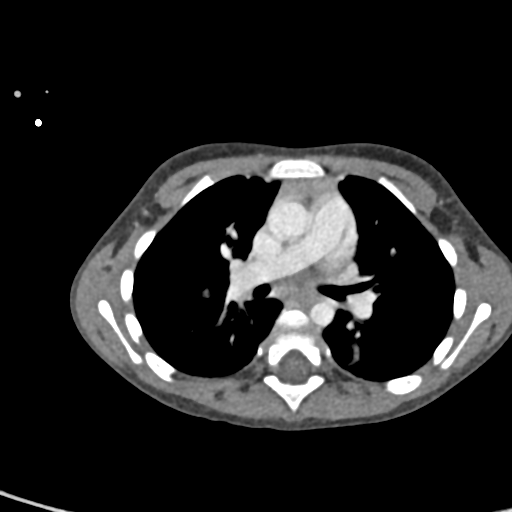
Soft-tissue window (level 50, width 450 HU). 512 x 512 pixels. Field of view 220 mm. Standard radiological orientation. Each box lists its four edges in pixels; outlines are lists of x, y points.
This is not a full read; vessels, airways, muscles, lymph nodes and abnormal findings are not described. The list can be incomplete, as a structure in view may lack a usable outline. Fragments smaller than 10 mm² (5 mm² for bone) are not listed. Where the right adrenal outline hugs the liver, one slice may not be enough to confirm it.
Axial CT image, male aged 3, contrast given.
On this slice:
| Structure | Location |
|---|---|
| Right lung | outline (233, 176) (246, 180) (259, 178) (266, 184) (276, 182) (278, 187) (263, 222) (251, 238) (246, 255) (237, 255) (234, 245) (226, 240) (227, 237) (232, 242) (239, 239) (236, 223) (232, 221) (224, 228) (219, 254) (227, 263) (227, 287) (214, 325) (217, 328) (223, 323) (231, 304) (237, 314) (248, 318) (247, 304) (255, 299) (254, 291) (259, 286) (266, 285) (269, 289) (264, 298) (276, 300) (281, 308) (251, 358) (238, 369) (223, 375) (188, 373) (168, 362) (148, 340) (134, 306) (134, 275) (144, 253) (170, 221) (201, 192) |
| Heart | outline (331, 191) (339, 193) (354, 219) (357, 237) (351, 261) (356, 274) (339, 283) (321, 270) (311, 268) (276, 282) (268, 281) (256, 261) (254, 240) (266, 225) (273, 203) (285, 196) (316, 198) |
| Spinal canal | outline (290, 353) (300, 353) (303, 355) (307, 360) (309, 366) (306, 376) (300, 381) (294, 383) (284, 379) (279, 372) (279, 366) (282, 359) (287, 354) |
| Thymus | outline (289, 179) (327, 179) (329, 181) (329, 188) (325, 192) (315, 196) (308, 193) (286, 195) (282, 192) (281, 188) (282, 185) |
| Esophagus | left=293, top=292, right=315, bottom=309 |
| Left lung | outline (340, 312) (346, 318) (344, 327) (353, 339) (350, 345) (351, 357) (344, 366) (342, 366) (334, 358) (332, 350) (324, 338) (324, 331) (334, 321) (336, 315); outline (349, 176) (371, 180) (392, 194) (435, 241) (453, 276) (451, 318) (441, 340) (422, 364) (390, 379) (368, 379) (357, 371) (362, 362) (358, 343) (362, 327) (372, 317) (374, 303) (382, 293) (376, 290) (380, 285) (376, 274) (364, 271) (357, 259) (358, 223) (352, 206) (340, 189) (341, 183) |
| Bones | outline (101, 300) (105, 300) (109, 304) (113, 318) (119, 331) (132, 350) (140, 357) (141, 361) (139, 363) (135, 363) (132, 360) (118, 334) (110, 323) (100, 313) (98, 309) (98, 303); left=120, top=270, right=133, bottom=300; left=125, top=314, right=141, bottom=342; left=134, top=231, right=155, bottom=257; left=145, top=352, right=173, bottom=381; outline (205, 176) (208, 176) (213, 182) (196, 193) (187, 201) (182, 203) (188, 193); outline (268, 376) (274, 376) (280, 383) (291, 386) (303, 385) (312, 376) (318, 376) (323, 381) (317, 387) (306, 394) (300, 400) (295, 409) (292, 409) (286, 400) (264, 381) (264, 379); outline (289, 334) (307, 336) (311, 338) (313, 341) (313, 345) (319, 350) (319, 364) (313, 364) (299, 349) (291, 348) (274, 365) (272, 365) (268, 361) (270, 347) (277, 342) (280, 336) (285, 336); outline (283, 160) (308, 160) (318, 165) (323, 174) (312, 177) (287, 177) (273, 168) (278, 162); left=279, top=310, right=307, bottom=326; outline (381, 178) (384, 178) (392, 184) (402, 194) (413, 206) (414, 212) (379, 181); left=387, top=375, right=421, bottom=394; left=434, top=337, right=452, bottom=364; left=439, top=239, right=456, bottom=265; outline (482, 303) (486, 303) (489, 305) (489, 315) (474, 328) (458, 351) (453, 361) (446, 368) (443, 368) (441, 366) (442, 363) (452, 354) (462, 341) (473, 321) (478, 306); left=454, top=289, right=466, bottom=318 |
| Skin surface | outline (222, 142) (296, 147) (373, 143) (406, 151) (427, 162) (447, 181) (496, 244) (510, 254) (510, 342) (429, 403) (409, 413) (374, 423) (305, 430) (247, 427) (179, 411) (141, 391) (109, 366) (80, 333) (70, 303) (74, 278) (96, 242) (160, 165) (190, 148) |